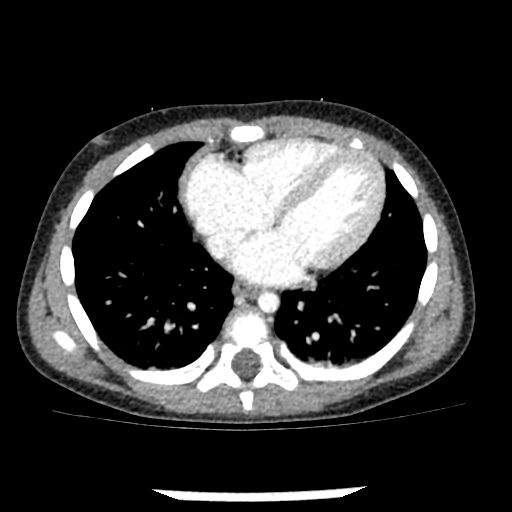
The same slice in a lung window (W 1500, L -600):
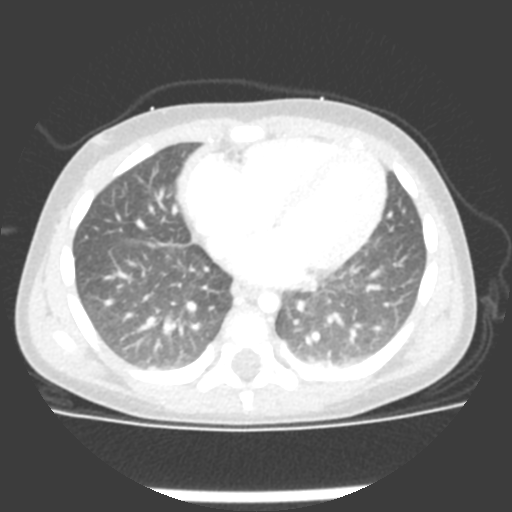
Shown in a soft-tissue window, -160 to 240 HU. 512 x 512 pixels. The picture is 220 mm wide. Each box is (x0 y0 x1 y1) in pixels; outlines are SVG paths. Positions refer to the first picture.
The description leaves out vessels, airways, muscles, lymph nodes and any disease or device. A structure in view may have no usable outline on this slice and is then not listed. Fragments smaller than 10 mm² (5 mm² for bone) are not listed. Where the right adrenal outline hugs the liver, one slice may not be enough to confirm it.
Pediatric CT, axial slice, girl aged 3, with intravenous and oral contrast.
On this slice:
Right lung at outline M190 142L198 145L184 160L173 191L165 196L169 198L172 195L171 214L181 215L189 233V243L199 246L231 277V305L213 338L201 347L192 337L203 326L194 319L198 305L193 299H185L179 310L170 309L164 314L154 307L153 312L125 333L119 342L138 334L135 340L121 347H112L96 328L78 292L74 256L76 231L94 199L119 176L169 146Z with a hole M161 187L164 188L162 202L165 210L157 205L153 196Z with a hole M148 241L189 245L151 248L146 243Z with a hole M117 266L132 275L129 284L119 278H103Z. Left lung: (276 308 293 338); outline M390 172L411 199L419 217L425 264L413 304L403 320H400L396 308L403 301L402 295L395 301L381 303L384 308H393L395 320L392 325L384 318L371 324L357 321L356 308L351 321H348L338 309L344 307V302L336 304L332 296L342 291L353 294L360 289L369 294L383 289L379 283L368 281L379 276L384 267L380 265L372 270L365 281L359 280L357 275L364 266L353 259L369 243L382 221Z. Heart at outline M286 136L324 138L364 150L383 169L385 194L375 225L349 256L303 285L276 288L234 275L212 257L192 224L187 188L196 164L211 151Z. Thymus: outline M208 144H216L217 147L203 155L194 165L186 185V212L184 213L177 194L178 178L190 157L199 148Z. Esophagus: (233 280 260 299). The right nipple area is at (91 133 111 158). The bone is at (54 332 74 350); (60 247 73 284); outline M70 295L74 296L77 299L93 328L95 338L97 341L96 348L93 347L84 337L70 311L68 305V297Z; (70 191 92 227); (115 144 152 173); outline M209 346H211L213 349V358L197 377L186 383H152L137 379L131 373L133 370L167 371L182 368L194 362Z; outline M250 313L257 315L262 320L266 330L262 340L271 346L274 359L294 374L297 384L292 389H286L271 382L260 387L255 386L254 379L263 367L261 357L250 347H243L233 355L231 360V369L238 377L240 384L233 387L226 383H219L206 391L200 390L198 383L217 365L223 346L235 343L230 334L232 325L237 318Z; (231 126 263 141); (240 391 253 409); outline M409 324L412 325L411 331L398 350L378 369L357 379H305L291 366L281 353V346L284 345L297 360L304 364L324 369H344L359 364L374 355Z; (394 164 417 196); (419 263 437 303); (424 215 437 251). The body surface (skin) is at outline M292 99L335 102L371 113L407 136L435 169L459 219L474 289L473 326L467 345L456 362L424 387L362 413L316 421L242 425L167 421L130 415L82 397L42 374L30 362L20 343L18 295L45 205L76 154L106 130L155 110L185 105Z.